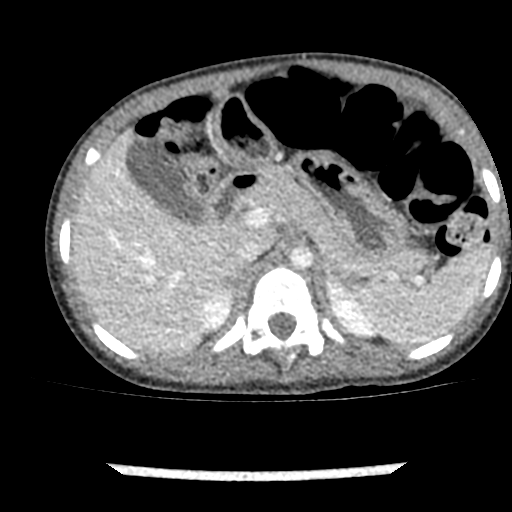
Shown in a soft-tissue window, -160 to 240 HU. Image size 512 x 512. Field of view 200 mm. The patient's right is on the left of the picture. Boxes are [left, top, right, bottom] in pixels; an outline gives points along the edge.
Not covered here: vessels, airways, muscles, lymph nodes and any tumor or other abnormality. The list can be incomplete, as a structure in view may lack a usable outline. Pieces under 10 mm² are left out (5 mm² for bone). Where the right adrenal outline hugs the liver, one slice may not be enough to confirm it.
CT, axial slice, 4 y, female, IV contrast given.
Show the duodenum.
Outline 241,171 258,171 261,173 261,176 257,184 239,200 235,210 227,219 222,221 214,220 210,213 209,207 212,195 228,176; about 2.3 cm² on this slice.
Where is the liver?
Outline 128,128 132,133 123,147 123,168 133,186 156,207 191,226 242,229 272,226 276,229 270,247 241,266 204,301 198,319 202,337 193,347 178,353 147,352 114,335 91,309 78,277 73,232 80,194 105,151; about 33.7 cm² on this slice.
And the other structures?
Spinal canal: [269, 312, 295, 336]
Gallbladder: outline 133,139 151,141 166,153 183,179 207,207 208,217 205,221 198,224 183,221 152,201 133,183 124,164 124,150 128,142; about 5.8 cm² on this slice
Spleen: outline 483,245 489,247 489,261 474,301 449,328 423,341 398,342 386,338 350,286 355,281 386,281 421,287 450,261; about 10.8 cm² on this slice
Stomach: outline 230,94 238,94 243,99 253,116 272,137 275,145 274,152 271,159 266,163 258,165 240,163 223,147 217,132 216,115 221,101; outline 303,153 330,156 364,179 404,222 406,238 401,247 383,255 366,255 357,251 296,172 295,158; about 13.7 cm² on this slice
Pancreas: outline 272,165 285,168 303,186 324,210 346,243 358,254 365,257 384,257 404,248 417,247 426,253 426,265 418,271 408,273 394,269 353,269 336,264 288,209 271,204 252,206 243,201 262,180 264,168; about 7.7 cm² on this slice
Large intestine: outline 200,92 208,94 212,99 211,115 202,137 216,153 222,166 221,179 208,197 202,195 186,179 164,147 153,140 138,136 133,129 133,123 139,116 183,96; outline 291,64 311,66 361,84 383,84 408,104 426,108 471,158 477,189 488,207 490,240 453,256 445,255 435,245 432,232 416,223 403,203 388,198 371,177 359,172 339,155 289,148 280,143 247,103 244,87 259,78 279,74; about 40.7 cm² on this slice
Left adrenal gland: [323, 267, 338, 296]
Right kidney: [200, 290, 231, 332]; about 1.5 cm² on this slice
Left kidney: outline 333,280 341,283 350,292 372,323 376,332 372,337 365,337 351,333 346,330 339,322 334,314 330,302 330,290; about 2.2 cm² on this slice
Skeleton: [59, 220, 70, 262]; [86, 148, 99, 164]; [94, 324, 136, 358]; outline 280,267 292,271 305,281 310,303 317,317 318,331 323,339 322,350 312,355 308,345 300,343 287,347 281,345 278,348 268,346 252,354 244,350 243,339 240,338 222,350 215,351 213,348 216,343 231,329 238,317 242,316 245,325 248,325 248,313 254,302 256,285 264,275 with a hole 278,311 292,314 297,322 294,331 284,342 270,331 267,323 269,316; [322, 318, 343, 342]; [409, 334, 451, 358]; [482, 169, 499, 202]; [483, 257, 501, 296]
Outer skin contour: outline 317,53 363,56 417,70 441,84 458,101 479,134 510,204 510,208 506,208 511,239 509,300 482,338 463,357 431,377 408,384 308,395 206,395 147,389 116,376 75,337 58,307 48,276 45,255 47,212 56,179 69,152 106,110 152,82 232,60